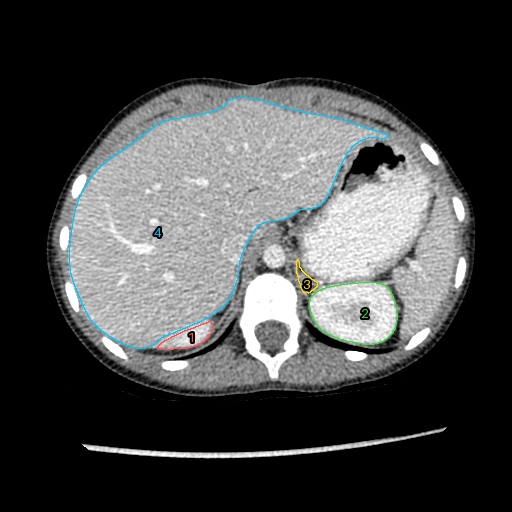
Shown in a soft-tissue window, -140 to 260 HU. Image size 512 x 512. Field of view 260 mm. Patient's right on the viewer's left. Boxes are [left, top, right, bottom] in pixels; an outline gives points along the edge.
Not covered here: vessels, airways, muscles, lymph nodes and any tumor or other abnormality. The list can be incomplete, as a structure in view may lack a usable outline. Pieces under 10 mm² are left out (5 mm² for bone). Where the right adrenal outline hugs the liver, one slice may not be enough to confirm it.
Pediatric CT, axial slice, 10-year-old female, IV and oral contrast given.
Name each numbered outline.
1: right kidney
2: left kidney
3: left adrenal gland
4: liver
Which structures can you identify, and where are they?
Spinal canal: [256, 321, 287, 348]
Left lung: [318, 334, 334, 344]
Liver: outline 238,97 339,118 383,132 388,137 369,137 356,143 345,156 327,197 320,205 300,209 284,219 264,222 254,230 241,255 234,289 218,311 148,347 135,348 123,344 90,320 72,281 69,246 78,198 92,174 103,163 156,124 209,112
Spleen: outline 439,192 447,198 455,229 453,274 447,292 434,313 415,333 402,340 399,338 399,330 403,303 394,289 391,274 414,254
Stomach: outline 373,140 398,144 420,162 432,185 427,217 410,248 386,271 356,280 320,279 302,265 300,228 325,206 351,153 359,145
Right adrenal gland: [216, 309, 229, 327]
Left adrenal gland: [295, 259, 317, 293]
Right kidney: outline 208,321 212,323 212,330 209,336 201,343 186,348 159,349 157,347 161,342 171,336
Left kidney: outline 358,282 381,283 393,296 397,313 395,328 381,342 362,344 339,339 321,330 312,318 309,300 316,291 329,286
Skeleton: [59, 226, 69, 249]; [65, 282, 78, 310]; [72, 174, 86, 197]; [102, 337, 126, 358]; [162, 360, 187, 370]; outline 263,274 281,276 295,292 295,313 300,325 296,351 281,363 276,377 271,377 266,365 249,352 240,326 246,289 252,280 with a hole 267,319 282,321 290,329 290,336 284,344 284,351 273,357 259,351 259,343 254,335 254,327; [346, 351, 365, 361]; [406, 328, 429, 349]; [421, 144, 437, 163]; [453, 198, 464, 220]; [455, 258, 465, 286]
Outer skin contour: outline 292,77 336,80 379,96 418,125 447,159 467,193 475,223 471,277 453,320 435,345 404,369 375,381 326,394 266,391 191,397 151,389 118,375 80,342 64,318 51,286 46,256 48,229 68,176 110,119 128,103 158,86 186,78 258,83